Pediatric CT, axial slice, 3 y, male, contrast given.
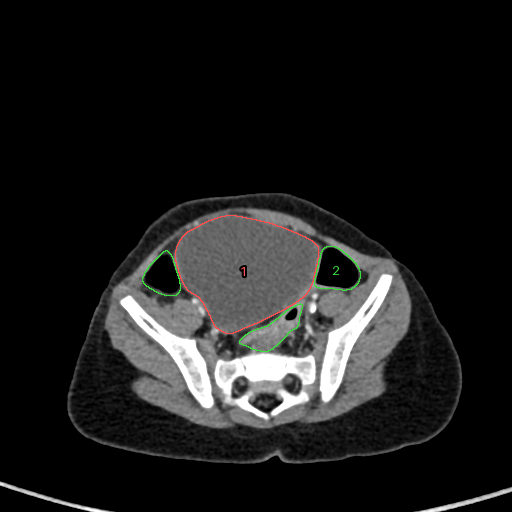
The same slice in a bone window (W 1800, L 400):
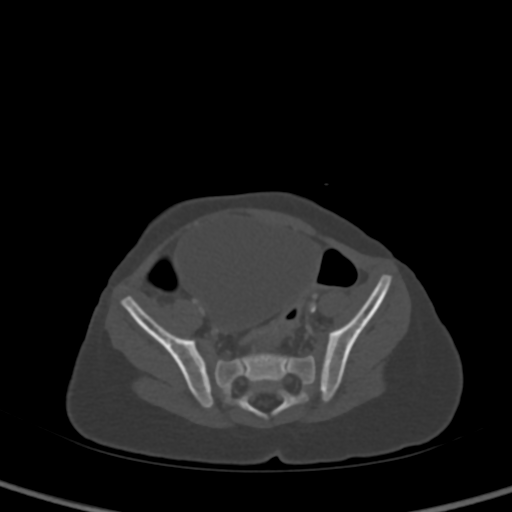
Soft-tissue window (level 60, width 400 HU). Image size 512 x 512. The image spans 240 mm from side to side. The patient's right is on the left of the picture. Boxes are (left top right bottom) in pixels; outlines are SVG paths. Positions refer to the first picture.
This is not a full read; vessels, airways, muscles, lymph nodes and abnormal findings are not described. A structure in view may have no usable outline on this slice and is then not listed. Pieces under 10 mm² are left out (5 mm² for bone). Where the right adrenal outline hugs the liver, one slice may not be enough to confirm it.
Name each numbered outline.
1: urinary bladder
2: large intestine
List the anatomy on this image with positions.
| Organ or tissue | Where |
|---|---|
| Large intestine | (142 250 180 295); outline M300 303L302 304V308L297 327L291 330L272 349L268 351H260L239 343V340L248 332L266 326L286 310Z; (314 246 360 290) |
| Urinary bladder | outline M225 215L281 226L312 240L319 252L312 284L302 298L233 333H225L214 326L203 303L184 286L175 261L176 246L187 231Z |
| Bones | outline M127 296H131L165 330L175 336L195 341V347L205 362L211 386L213 403L210 407H204L200 403L189 389L183 374L170 354L134 320L121 304V300Z; outline M262 353L293 358L312 356L315 366L313 381L304 384L302 378L293 372L286 373L278 380L263 379L251 381L244 375H238L231 382L229 391L230 400L227 401L226 394L216 382L214 373L217 362L219 360L230 362L235 359Z; outline M249 393L250 395L247 399L248 403L265 414L267 416L266 418L244 409L234 402L235 400Z; (272 390 307 415); outline M383 274L391 276L387 292L379 307L354 342L345 363L339 385L332 396L327 401H324L320 390V378L328 335L331 331L346 324L357 313Z |
| Skin surface | outline M256 192L287 193L329 210L378 242L417 279L449 334L461 367L459 400L451 418L436 435L417 445L374 456L323 463L230 465L133 453L93 441L76 428L67 407L76 359L108 281L143 232L164 212L183 202Z |